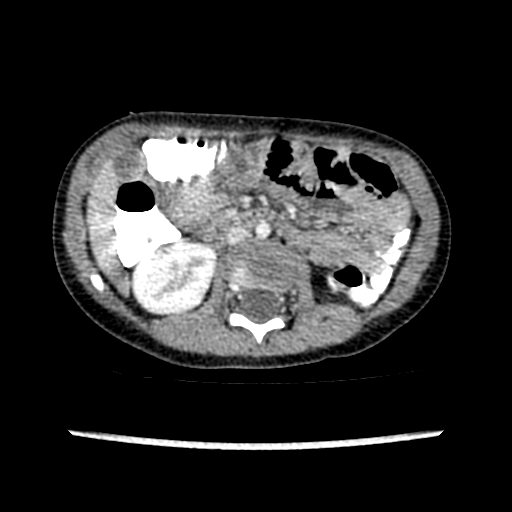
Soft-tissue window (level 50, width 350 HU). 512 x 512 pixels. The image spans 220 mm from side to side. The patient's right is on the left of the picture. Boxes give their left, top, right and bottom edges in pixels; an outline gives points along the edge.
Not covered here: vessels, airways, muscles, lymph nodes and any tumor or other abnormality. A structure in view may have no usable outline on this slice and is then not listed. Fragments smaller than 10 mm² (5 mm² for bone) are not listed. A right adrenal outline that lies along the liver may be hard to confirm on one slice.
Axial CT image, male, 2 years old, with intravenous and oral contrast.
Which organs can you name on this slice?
Spinal canal, liver, gallbladder, duodenum, small intestine, large intestine and right kidney.
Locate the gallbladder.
Outline (131, 149) (137, 149) (140, 151) (142, 159) (142, 169) (137, 176) (130, 179) (125, 179) (118, 176) (115, 173) (113, 168) (113, 162) (117, 155); about 1.4 cm² on this slice.
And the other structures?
- Spinal canal: outline (258, 289) (272, 292) (279, 299) (279, 307) (276, 313) (271, 318) (262, 321) (256, 321) (246, 317) (242, 314) (240, 309) (240, 302) (242, 296) (248, 292)
- Liver: outline (108, 160) (111, 163) (115, 181) (112, 197) (114, 251) (117, 261) (127, 273) (128, 291) (126, 296) (98, 265) (88, 231) (88, 197) (98, 172); about 5.3 cm² on this slice
- Duodenum: outline (257, 208) (266, 208) (279, 214) (286, 221) (287, 225) (281, 225) (265, 217) (254, 217) (240, 221) (230, 226) (226, 231) (226, 239) (221, 246) (216, 248) (206, 241) (206, 234) (217, 223) (227, 220) (242, 212); about 1.9 cm² on this slice
- Small intestine: outline (273, 133) (358, 148) (393, 166) (407, 193) (412, 213) (410, 224) (392, 234) (391, 245) (387, 249) (377, 247) (373, 250) (373, 256) (384, 264) (380, 272) (371, 274) (347, 258) (330, 267) (310, 261) (285, 241) (286, 229) (290, 225) (287, 219) (267, 206) (251, 207) (221, 218) (198, 235) (182, 231) (160, 208) (159, 184) (189, 184) (195, 175) (205, 178) (226, 158) (231, 141) (252, 142); about 38.1 cm² on this slice
- Large intestine: outline (141, 177) (153, 188) (157, 195) (159, 210) (181, 233) (181, 236) (174, 241) (158, 245) (132, 266) (126, 268) (122, 265) (116, 248) (114, 221) (117, 211) (114, 199) (119, 184); outline (178, 136) (223, 137) (228, 144) (226, 154) (215, 168) (205, 176) (195, 173) (188, 182) (156, 181) (146, 168) (146, 157) (142, 151) (142, 144) (151, 137) (172, 138); outline (406, 227) (411, 228) (411, 233) (395, 270) (383, 291) (369, 307) (359, 305) (344, 291) (330, 289) (327, 282) (328, 272) (336, 265) (345, 261) (357, 264) (373, 277) (381, 274) (385, 269) (386, 263) (382, 258) (375, 256) (375, 251) (378, 249) (382, 252) (387, 251) (392, 246) (393, 236); about 17.6 cm² on this slice
- Right kidney: outline (180, 242) (204, 244) (214, 252) (216, 262) (207, 288) (199, 303) (187, 311) (149, 311) (134, 295) (134, 270) (153, 251); about 8.7 cm² on this slice
- Skeleton: left=91, top=275, right=103, bottom=290; outline (234, 313) (242, 315) (255, 324) (263, 324) (271, 319) (279, 318) (281, 319) (284, 325) (280, 328) (268, 330) (259, 342) (247, 328) (239, 325) (232, 325) (230, 323) (230, 316)
- Outer skin contour: outline (154, 110) (328, 120) (362, 126) (402, 142) (429, 168) (449, 211) (450, 250) (436, 291) (415, 316) (375, 345) (352, 355) (290, 368) (184, 368) (154, 358) (112, 336) (84, 313) (61, 279) (52, 241) (54, 203) (68, 162) (92, 134) (120, 117)